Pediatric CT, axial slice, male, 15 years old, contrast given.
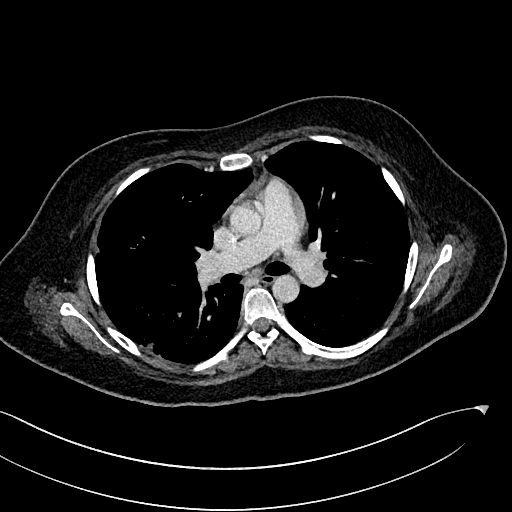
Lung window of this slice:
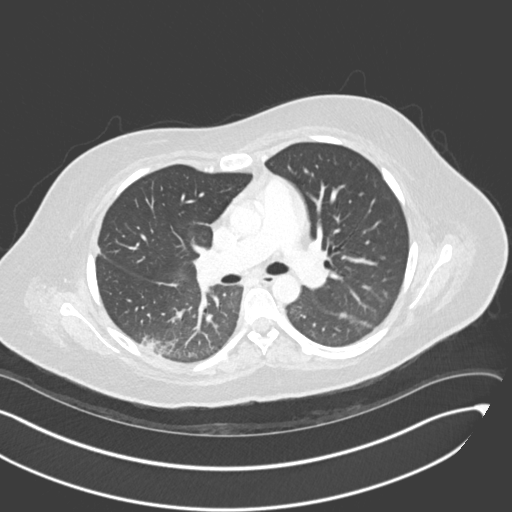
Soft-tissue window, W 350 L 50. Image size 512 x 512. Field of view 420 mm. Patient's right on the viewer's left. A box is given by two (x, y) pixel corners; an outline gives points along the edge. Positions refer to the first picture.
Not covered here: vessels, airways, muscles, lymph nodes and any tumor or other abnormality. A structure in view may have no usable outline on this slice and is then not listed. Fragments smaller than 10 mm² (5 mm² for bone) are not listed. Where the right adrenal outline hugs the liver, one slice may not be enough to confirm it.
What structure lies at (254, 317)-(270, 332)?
Spinal canal.
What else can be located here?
- Right lung: outline (174, 163) (189, 164) (207, 172) (248, 170) (253, 175) (251, 182) (213, 227) (211, 247) (201, 249) (194, 262) (197, 281) (203, 291) (226, 274) (241, 277) (243, 293) (237, 326) (216, 353) (189, 364) (165, 359) (149, 347) (133, 341) (113, 324) (100, 300) (94, 263) (98, 231) (108, 206) (135, 180)
- Left lung: outline (297, 142) (340, 144) (364, 156) (377, 167) (399, 201) (407, 223) (409, 250) (397, 298) (377, 326) (348, 345) (332, 347) (317, 343) (301, 333) (286, 314) (286, 306) (299, 296) (302, 286) (319, 288) (328, 277) (338, 277) (324, 266) (329, 258) (322, 247) (322, 228) (318, 225) (317, 235) (314, 238) (310, 236) (304, 200) (291, 183) (265, 165) (271, 156) with a hole (322, 186) (324, 194) (318, 210) (314, 201) (319, 198) with a hole (335, 189) (336, 197) (332, 200) (331, 193) with a hole (350, 257) (362, 257) (372, 263) (353, 262)
- Thymus: (252, 164)-(264, 180)
- Esophagus: (260, 276)-(274, 285)
- Bones: outline (66, 302) (69, 303) (93, 327) (101, 337) (117, 351) (113, 350) (106, 345) (96, 335) (90, 326) (81, 318) (74, 315) (63, 315) (60, 312) (60, 308); outline (90, 256) (93, 259) (98, 302) (94, 299) (87, 281) (86, 269) (88, 259); outline (108, 328) (119, 332) (129, 339) (135, 345) (139, 353) (132, 353) (122, 346) (112, 337) (108, 331); outline (141, 169) (147, 169) (147, 171) (130, 182) (119, 192) (117, 192) (119, 187) (133, 173); outline (240, 333) (242, 333) (241, 336) (233, 347) (225, 353) (224, 359) (221, 359) (203, 369) (195, 369) (198, 365) (216, 355); (220, 154)-(251, 169); outline (258, 288) (265, 290) (270, 295) (279, 314) (283, 316) (296, 331) (308, 340) (321, 346) (328, 348) (354, 346) (384, 329) (386, 331) (370, 347) (351, 357) (328, 358) (313, 353) (308, 354) (304, 352) (302, 346) (276, 320) (260, 316) (249, 323) (245, 319) (244, 300) (246, 295) (250, 290); outline (273, 329) (275, 329) (278, 333) (266, 348) (265, 353) (263, 353) (262, 349) (248, 337) (248, 334) (251, 331) (254, 331) (259, 334) (259, 339) (267, 339) (269, 337) (268, 333); (313, 136)-(340, 143); outline (383, 169) (386, 170) (395, 180) (403, 196) (403, 201) (398, 197) (385, 179); outline (414, 243) (417, 245) (417, 259) (415, 269) (413, 271) (413, 275) (409, 285) (407, 288) (405, 288) (406, 268) (408, 265) (410, 249); outline (447, 244) (451, 246) (450, 258) (435, 269) (429, 278) (427, 285) (420, 297) (413, 306) (410, 307) (428, 280) (431, 271) (439, 259) (443, 247)
- Skin surface: outline (316, 96) (364, 98) (396, 111) (493, 207) (507, 240) (507, 257) (489, 302) (474, 319) (398, 365) (356, 383) (307, 395) (225, 405) (166, 407) (116, 397) (47, 369) (1, 343) (0, 259) (22, 236) (55, 181) (76, 159) (127, 134) (168, 128) (225, 126) (289, 102)